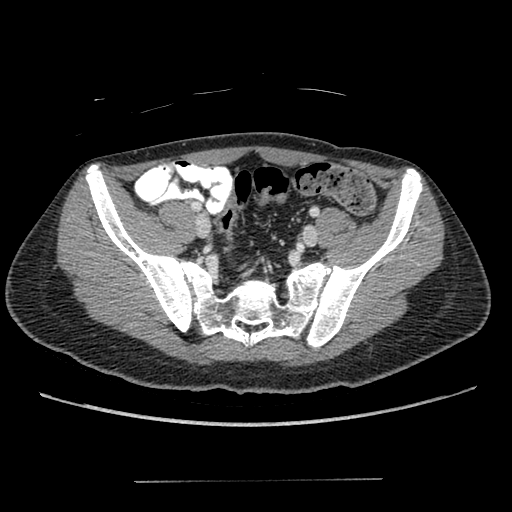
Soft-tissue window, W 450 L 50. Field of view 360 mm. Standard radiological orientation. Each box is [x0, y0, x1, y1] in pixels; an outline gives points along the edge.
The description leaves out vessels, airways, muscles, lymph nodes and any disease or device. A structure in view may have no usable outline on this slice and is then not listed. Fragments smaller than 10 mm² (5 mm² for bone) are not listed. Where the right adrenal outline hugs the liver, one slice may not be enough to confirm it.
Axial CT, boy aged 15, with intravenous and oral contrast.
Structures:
- Small intestine: outline 175,159 187,160 198,166 225,166 228,169 231,175 229,193 217,212 209,212 198,199 194,198 170,199 150,205 136,193 134,185 143,173 157,164
- Large intestine: outline 323,160 344,164 371,179 376,193 372,212 357,215 331,197 303,197 294,189 280,206 273,202 260,206 251,199 236,223 236,253 231,263 223,247 225,239 213,220 232,194 235,172 246,166 251,169 258,165 276,165 295,172 302,166
- Skeleton: outline 92,165 96,165 101,173 125,231 143,251 173,257 178,262 197,264 211,278 213,293 221,298 226,298 248,281 265,282 274,288 275,299 280,306 284,306 290,296 287,281 294,270 315,263 329,268 336,265 353,269 365,263 383,245 393,224 402,180 408,169 419,175 421,191 402,240 364,274 343,323 326,342 319,346 308,343 314,321 312,315 296,336 268,336 250,344 225,336 221,331 204,333 193,310 185,331 167,316 141,268 111,240 100,221 86,179 87,170 with a hole 184,274 192,283 197,296 192,307 190,291 with a hole 236,319 248,324 265,322 267,326 250,335 234,323
- Outer skin contour: outline 238,132 296,134 339,146 383,152 419,167 448,201 481,260 489,284 490,306 480,329 418,365 364,387 282,394 144,387 101,373 44,347 17,325 4,300 4,285 11,263 27,234 78,167 107,154 187,138